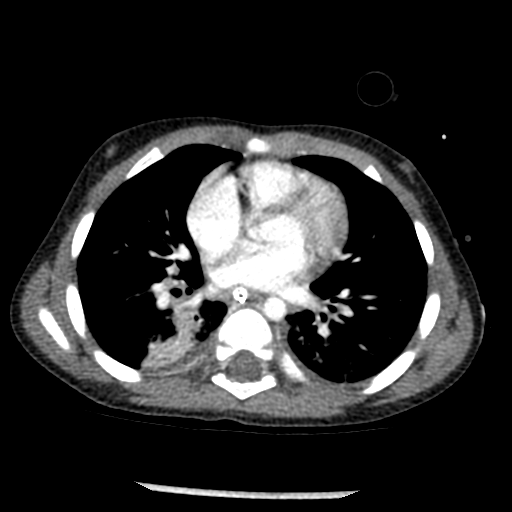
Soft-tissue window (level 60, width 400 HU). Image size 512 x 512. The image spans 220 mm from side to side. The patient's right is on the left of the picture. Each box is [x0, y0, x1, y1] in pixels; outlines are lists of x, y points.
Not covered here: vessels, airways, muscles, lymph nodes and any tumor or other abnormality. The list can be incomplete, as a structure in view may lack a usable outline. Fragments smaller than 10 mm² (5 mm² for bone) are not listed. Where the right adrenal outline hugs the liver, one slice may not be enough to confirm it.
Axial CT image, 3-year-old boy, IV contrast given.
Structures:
| Structure | Location |
|---|---|
| Spinal canal | outline 240,352 251,353 256,357 259,364 259,369 256,375 247,380 238,379 233,375 230,369 230,362 232,358 |
| Right lung | outline 196,144 215,146 237,154 201,176 185,210 185,228 194,248 201,280 195,286 180,276 181,266 185,267 195,256 182,240 174,244 170,230 166,228 163,234 169,241 164,237 161,239 171,251 146,250 149,257 165,262 165,274 143,290 124,298 126,302 149,295 150,306 159,315 157,322 146,325 140,334 144,350 136,365 128,365 111,355 90,328 80,293 78,261 96,215 123,184 175,150; [209, 302, 225, 318]; 29.4 cm² |
| Left lung | outline 304,156 334,158 351,165 385,188 411,222 425,262 425,295 415,327 399,350 378,353 363,341 351,342 344,334 344,328 351,327 349,322 358,312 354,301 371,302 380,297 378,294 356,293 350,287 342,287 336,293 323,297 311,287 334,265 346,261 357,264 362,257 345,249 350,237 350,214 344,192 334,181 295,162; 23.1 cm² |
| Heart | outline 253,161 277,161 311,172 335,186 343,198 347,231 340,251 320,274 297,287 268,289 221,271 204,256 190,233 187,214 194,198 222,175; 29.1 cm² |
| Thymus | outline 228,162 230,163 226,169 201,190 197,190 203,179 208,174 216,168 |
| Esophagus | [224, 285, 254, 304] |
| Bones | [39, 309, 69, 349]; outline 70,285 74,286 77,290 81,304 84,319 84,332 82,336 75,329 67,309 66,291; [72, 212, 93, 256]; outline 96,351 100,351 117,362 136,371 139,376 139,380 134,382 128,382 120,380 113,376 105,370 96,360 94,354; [127, 148, 162, 177]; outline 218,374 223,374 228,380 239,383 258,382 264,376 270,375 273,377 275,384 267,389 259,391 257,393 241,399 223,387 216,384 212,380 212,377; outline 247,308 260,314 269,328 271,339 262,348 271,350 271,357 269,359 263,359 255,355 252,351 243,348 237,350 225,359 220,360 216,356 217,347 225,347 227,344 218,338 219,327 233,314; [248, 138, 268, 151]; [282, 354, 303, 379]; [364, 165, 380, 181]; outline 407,351 414,352 413,359 407,368 397,378 391,383 376,391 371,393 364,392 371,385 375,377; [415, 221, 433, 263]; outline 432,294 436,294 439,297 439,310 432,328 428,334 423,338 420,333 420,321 426,302 |
| Skin surface | outline 190,116 262,124 338,126 371,136 404,156 423,177 457,235 481,299 483,333 478,349 462,375 428,401 379,421 339,427 257,427 153,417 112,409 80,394 39,364 14,332 10,315 12,297 24,269 78,174 92,154 116,133 153,120 |